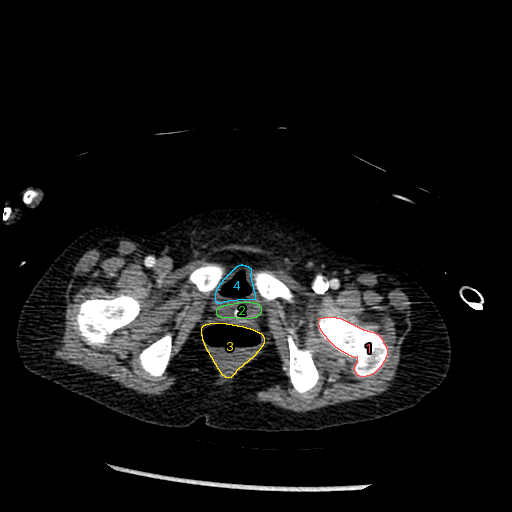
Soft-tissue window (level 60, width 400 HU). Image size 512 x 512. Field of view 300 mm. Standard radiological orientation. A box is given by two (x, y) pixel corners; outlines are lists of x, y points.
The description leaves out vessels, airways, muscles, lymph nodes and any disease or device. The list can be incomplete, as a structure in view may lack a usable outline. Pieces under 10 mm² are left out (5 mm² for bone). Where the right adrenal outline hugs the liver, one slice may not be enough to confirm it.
Axial CT, female, 6 years old, with intravenous and oral contrast.
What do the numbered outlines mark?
1: left proximal femur
2: urinary bladder
3: rectum
4: large intestine
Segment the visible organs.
Right proximal femur: outline (122, 296) (128, 296) (137, 302) (139, 309) (135, 316) (129, 322) (115, 329) (109, 339) (104, 343) (94, 343) (87, 340) (80, 332) (78, 326) (78, 311) (82, 303) (88, 300) (114, 300)
Rectum: outline (209, 323) (226, 323) (253, 329) (263, 335) (264, 343) (256, 354) (231, 377) (225, 377) (217, 368) (202, 340) (201, 327)
Large intestine: outline (241, 264) (251, 268) (250, 275) (255, 293) (255, 299) (238, 299) (217, 303) (215, 301) (215, 292) (217, 287) (236, 266)
Urinary bladder: outline (238, 302) (257, 303) (261, 307) (261, 312) (259, 315) (252, 318) (220, 317) (216, 314) (216, 309) (218, 307)
Left proximal femur: outline (324, 317) (341, 318) (364, 330) (378, 334) (387, 348) (387, 355) (382, 365) (370, 375) (357, 375) (353, 368) (357, 358) (335, 347) (320, 330) (318, 319)
Other bones: outline (166, 336) (169, 336) (171, 339) (170, 354) (166, 366) (160, 375) (152, 375) (143, 367) (140, 355) (152, 344); outline (207, 266) (214, 266) (219, 268) (221, 271) (221, 275) (212, 289) (208, 291) (201, 291) (196, 284) (191, 280) (190, 276) (197, 269); outline (262, 273) (269, 274) (280, 281) (288, 289) (290, 297) (288, 299) (281, 296) (272, 299) (264, 297) (260, 293) (256, 285) (256, 278) (259, 274); outline (289, 337) (291, 338) (298, 350) (309, 352) (318, 374) (318, 378) (315, 384) (304, 392) (299, 392) (294, 387) (289, 374)
Skin surface: outline (226, 208) (252, 208) (277, 214) (298, 224) (336, 252) (390, 266) (410, 276) (431, 299) (447, 331) (451, 353) (441, 382) (406, 409) (346, 425) (309, 431) (232, 431) (199, 422) (173, 429) (143, 423) (107, 409) (37, 375) (24, 362) (16, 339) (24, 303) (50, 265) (79, 236) (102, 226) (123, 226) (152, 233) (191, 216)